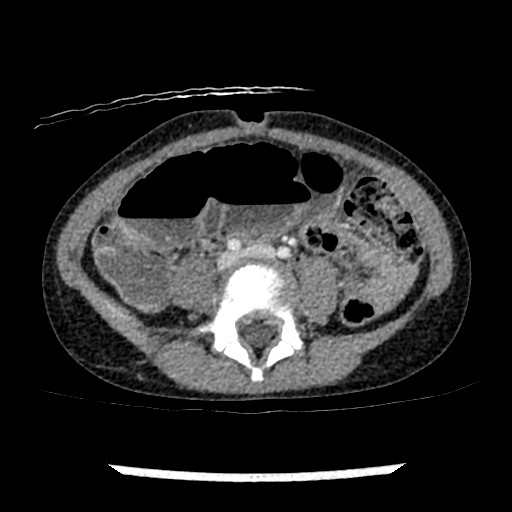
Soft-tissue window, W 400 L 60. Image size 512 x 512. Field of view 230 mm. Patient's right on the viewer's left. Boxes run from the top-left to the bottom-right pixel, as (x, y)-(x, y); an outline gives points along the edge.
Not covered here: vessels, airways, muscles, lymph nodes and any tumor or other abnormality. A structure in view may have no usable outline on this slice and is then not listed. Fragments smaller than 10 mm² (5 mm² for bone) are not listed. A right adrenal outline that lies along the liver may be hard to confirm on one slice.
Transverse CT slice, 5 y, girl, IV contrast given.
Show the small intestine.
At (199, 200)-(223, 237); (300, 150)-(344, 221); outline (373, 248) (389, 250) (419, 265) (418, 273) (404, 299) (393, 309) (379, 317) (374, 302) (366, 296) (354, 276) (354, 269) (360, 255).
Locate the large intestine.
Outline (234, 141) (263, 141) (287, 148) (296, 158) (299, 175) (312, 194) (307, 210) (295, 222) (280, 229) (259, 234) (232, 232) (219, 240) (217, 233) (224, 222) (225, 207) (214, 198) (208, 199) (197, 217) (197, 226) (203, 234) (201, 240) (168, 253) (173, 271) (167, 307) (154, 316) (138, 312) (99, 272) (91, 246) (94, 230) (122, 193) (159, 162) (183, 152); outline (361, 173) (376, 174) (386, 180) (411, 212) (423, 239) (425, 253) (422, 261) (414, 261) (386, 247) (373, 246) (362, 251) (348, 268) (328, 255) (308, 250) (301, 243) (298, 236) (301, 225) (318, 219) (330, 220) (346, 231) (359, 235) (345, 216) (342, 204) (350, 195) (355, 178); (341, 275)-(375, 326).
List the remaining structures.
Skeleton: outline (247, 265) (259, 265) (273, 270) (280, 279) (287, 282) (281, 289) (290, 289) (296, 296) (294, 301) (286, 300) (285, 305) (290, 312) (301, 346) (291, 355) (269, 366) (266, 362) (272, 348) (281, 340) (284, 320) (268, 308) (256, 308) (243, 314) (234, 323) (237, 340) (247, 352) (250, 365) (261, 370) (261, 380) (252, 379) (250, 367) (226, 355) (222, 350) (218, 351) (214, 347) (215, 334) (211, 330) (201, 330) (214, 321) (229, 279) (237, 270)
Outer skin contour: outline (212, 107) (247, 117) (276, 110) (300, 110) (328, 116) (389, 144) (432, 180) (460, 222) (470, 260) (469, 296) (463, 319) (449, 345) (435, 360) (398, 382) (367, 391) (296, 400) (212, 402) (156, 397) (117, 387) (91, 373) (68, 353) (50, 323) (42, 287) (44, 249) (56, 216) (94, 172) (135, 140) (178, 114)